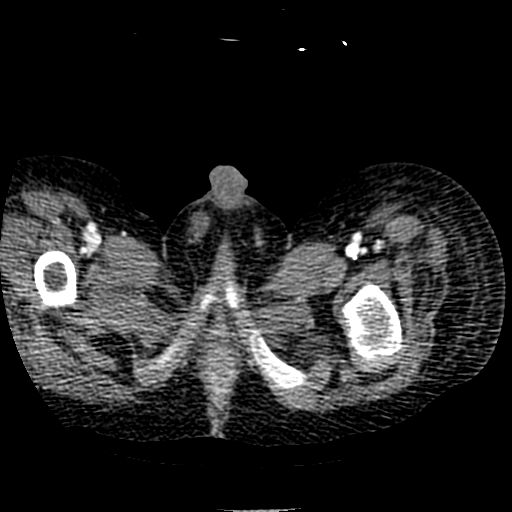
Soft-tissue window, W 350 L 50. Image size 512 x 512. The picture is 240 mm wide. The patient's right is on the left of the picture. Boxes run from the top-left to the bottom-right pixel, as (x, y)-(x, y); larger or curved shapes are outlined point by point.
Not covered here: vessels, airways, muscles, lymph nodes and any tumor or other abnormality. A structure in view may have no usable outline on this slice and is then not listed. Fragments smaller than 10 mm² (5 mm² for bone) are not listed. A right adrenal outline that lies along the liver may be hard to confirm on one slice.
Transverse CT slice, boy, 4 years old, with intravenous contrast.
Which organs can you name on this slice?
Rectum, gonad (testis) and left proximal femur.
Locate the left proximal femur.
Outline (367, 285) (377, 286) (387, 297) (395, 310) (400, 328) (401, 344) (399, 348) (376, 361) (369, 360) (354, 349) (343, 310) (343, 307).
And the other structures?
- Rectum: (205, 351)-(234, 386)
- Gonad (testis): (190, 211)-(210, 238)
- Other bones: (35, 252)-(74, 304); outline (260, 339) (279, 360) (303, 375) (303, 378) (299, 384) (291, 387) (278, 386) (278, 383) (269, 375) (269, 373) (264, 367) (268, 364) (262, 360) (265, 356) (260, 350)
- Skin surface: outline (46, 154) (72, 156) (101, 166) (119, 181) (143, 212) (158, 221) (172, 218) (199, 196) (212, 175) (221, 168) (238, 172) (252, 193) (286, 220) (303, 215) (334, 184) (366, 166) (401, 161) (436, 169) (458, 182) (474, 198) (489, 221) (501, 251) (508, 295) (493, 349) (474, 376) (407, 419) (380, 430) (323, 443) (258, 446) (214, 438) (127, 441) (71, 425) (54, 412) (32, 379) (1, 302) (1, 209) (20, 164) (32, 156)